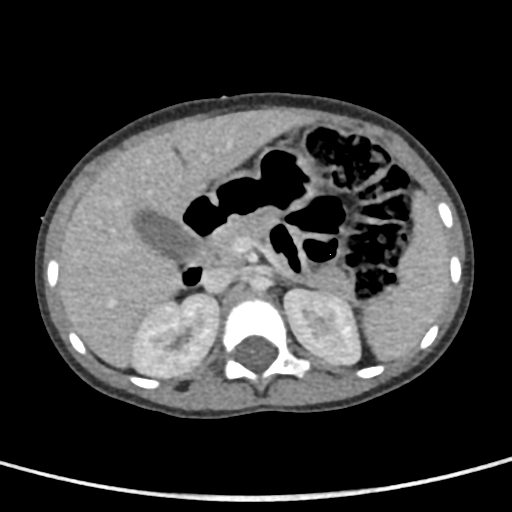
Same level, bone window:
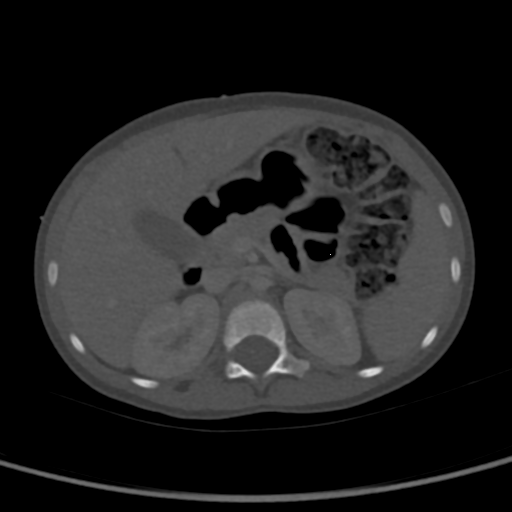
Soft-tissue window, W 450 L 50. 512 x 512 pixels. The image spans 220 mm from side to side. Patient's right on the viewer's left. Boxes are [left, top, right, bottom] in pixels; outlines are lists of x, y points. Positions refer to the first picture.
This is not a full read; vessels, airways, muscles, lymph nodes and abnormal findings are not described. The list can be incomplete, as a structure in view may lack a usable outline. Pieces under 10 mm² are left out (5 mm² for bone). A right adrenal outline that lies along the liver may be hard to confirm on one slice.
Axial CT image, female aged 3, with contrast.
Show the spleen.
Outline 417,191 423,192 430,200 443,232 447,253 445,294 437,315 412,346 397,357 381,360 368,343 361,315 368,306 386,298 400,284 400,266 416,230 413,199.
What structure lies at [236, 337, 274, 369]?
Spinal canal.
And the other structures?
Liver: outline 262,110 289,112 314,119 271,137 232,169 210,179 204,188 187,200 176,218 152,206 134,207 127,213 126,224 137,241 156,257 176,266 178,289 138,321 129,344 127,365 118,367 109,363 87,344 74,327 61,290 64,238 82,197 110,164 146,140 203,120
Gallbladder: outline 143,207 158,210 189,230 200,244 197,256 190,261 174,262 155,254 142,244 128,224 128,215 132,210
Right kidney: outline 200,293 213,298 219,312 216,332 205,355 194,367 180,375 161,378 139,372 132,364 131,347 140,321 162,304 179,303
Duodenum: outline 201,192 209,194 213,202 227,216 229,223 227,226 218,230 210,240 209,259 202,282 195,287 184,288 180,283 180,273 186,265 193,262 200,254 201,241 180,220 180,216 188,202
Pancreas: outline 265,212 272,212 275,216 275,220 265,230 262,237 241,236 233,242 233,248 241,255 241,261 239,263 230,265 210,264 212,240 218,232 230,226 234,221 246,220; outline 325,266 333,266 343,272 348,280 351,290 351,296 349,298 336,292 307,285 302,281 302,279 306,275
Stomach: outline 270,147 287,147 301,153 317,178 310,196 285,212 266,209 242,219 229,216 214,200 212,187 230,174 251,171 258,156
Small intestine: outline 319,192 332,192 345,202 348,213 345,233 340,242 337,261 330,264 312,264 309,271 297,282 284,276 276,268 266,249 266,233 279,214 289,212
Left kidney: outline 294,289 333,293 347,303 355,321 360,345 360,357 354,363 348,365 330,363 309,351 299,341 284,309 284,296
Large intestine: outline 315,123 369,136 393,155 412,180 408,241 398,266 397,280 385,295 365,304 354,300 350,272 341,259 356,203 349,195 334,189 330,185 329,174 314,166 302,150 302,135
Bones: [48, 261, 58, 285]; [70, 333, 85, 353]; [131, 377, 158, 388]; outline 249,300 266,302 277,311 285,329 287,350 297,360 309,363 309,367 301,376 295,373 273,373 264,376 264,373 278,357 280,351 273,342 263,335 248,335 232,349 229,351 227,349 224,343 224,335 228,317 235,307; [226, 360, 255, 379]; [358, 366, 383, 377]; [421, 326, 437, 347]; [438, 203, 452, 227]; [450, 257, 460, 282]
Skin surface: outline 250,92 311,94 368,108 407,130 437,160 459,194 473,241 473,286 461,326 447,349 414,379 368,401 333,411 265,411 225,419 186,419 111,397 89,385 73,371 44,324 37,297 35,256 46,209 77,162 123,126 180,102